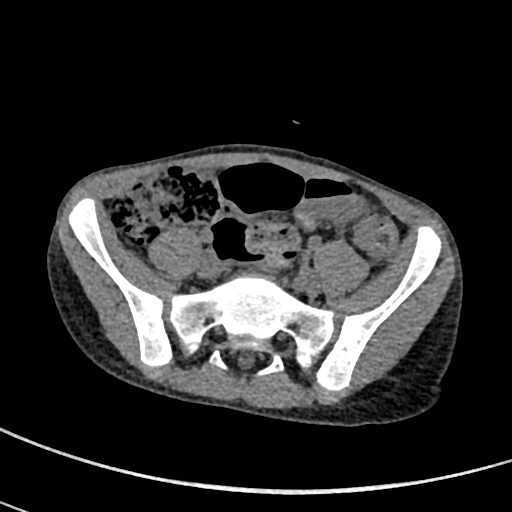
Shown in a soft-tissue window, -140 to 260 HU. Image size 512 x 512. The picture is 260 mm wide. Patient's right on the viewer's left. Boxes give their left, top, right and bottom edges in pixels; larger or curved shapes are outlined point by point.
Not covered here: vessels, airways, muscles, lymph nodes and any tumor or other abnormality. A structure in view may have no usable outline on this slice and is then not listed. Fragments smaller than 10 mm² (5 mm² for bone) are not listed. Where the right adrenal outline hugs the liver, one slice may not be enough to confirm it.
Pediatric CT, axial slice, male, 8 years old.
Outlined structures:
Large bowel: outline (258, 160) (272, 160) (300, 173) (305, 178) (304, 196) (289, 215) (266, 214) (251, 218) (243, 266) (220, 277) (205, 280) (198, 275) (204, 243) (201, 225) (169, 227) (140, 249) (122, 241) (110, 225) (107, 215) (109, 202) (129, 183) (154, 170) (185, 164) (201, 170) (217, 183) (216, 172) (219, 169); outline (377, 212) (388, 215) (394, 221) (399, 232) (399, 243) (393, 255) (385, 263) (373, 266) (365, 259) (352, 242) (351, 232) (354, 225) (360, 219); area 39.5 cm². Rectum at outline (263, 216) (276, 216) (289, 220) (301, 232) (303, 238) (301, 251) (293, 267) (286, 272) (267, 274) (247, 267) (250, 247) (250, 222); area 7.1 cm². The small bowel is at outline (309, 176) (348, 181) (368, 201) (371, 210) (359, 217) (342, 235) (328, 228) (303, 231) (292, 214) (306, 196) (307, 177); area 8.2 cm². Bone: outline (86, 198) (94, 202) (103, 245) (114, 266) (133, 286) (154, 295) (162, 302) (161, 319) (171, 350) (171, 357) (164, 364) (152, 366) (142, 361) (137, 329) (126, 297) (111, 276) (84, 247) (69, 222) (69, 215) (74, 207); outline (238, 278) (266, 280) (307, 306) (332, 312) (331, 335) (320, 349) (309, 356) (308, 365) (299, 362) (296, 339) (283, 329) (268, 337) (257, 338) (250, 333) (230, 333) (219, 323) (208, 328) (196, 348) (190, 350) (190, 345) (170, 319) (172, 298) (208, 292); left=210, top=350, right=225, bottom=368; left=259, top=355, right=283, bottom=375; outline (426, 226) (431, 228) (440, 240) (439, 253) (430, 272) (374, 330) (355, 362) (348, 384) (338, 390) (324, 387) (318, 381) (317, 373) (338, 340) (344, 320) (347, 316) (362, 314) (379, 307) (398, 288) (412, 259) (418, 229). Body surface (skin): outline (235, 143) (287, 148) (325, 158) (421, 200) (445, 221) (459, 252) (463, 297) (451, 362) (435, 400) (426, 410) (401, 421) (364, 426) (288, 422) (181, 401) (135, 387) (97, 367) (75, 345) (54, 304) (46, 268) (52, 226) (67, 191) (84, 176) (102, 168) (166, 158) (205, 146).